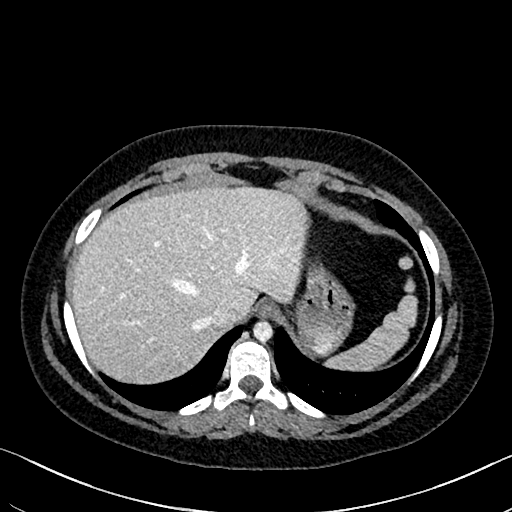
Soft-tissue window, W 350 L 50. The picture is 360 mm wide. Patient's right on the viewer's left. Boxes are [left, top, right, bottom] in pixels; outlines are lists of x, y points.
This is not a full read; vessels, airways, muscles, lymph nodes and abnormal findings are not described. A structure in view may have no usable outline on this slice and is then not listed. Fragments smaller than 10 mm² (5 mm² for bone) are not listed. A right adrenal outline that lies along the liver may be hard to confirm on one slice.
Axial CT image, girl, 9 years old, with contrast.
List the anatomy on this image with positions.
Liver: outline 212,188 277,190 296,196 306,206 311,227 301,277 290,302 278,302 261,291 248,314 240,320 228,308 216,309 209,322 224,328 223,332 190,369 177,377 136,383 109,375 90,359 74,312 74,278 82,247 97,228 127,206 167,194
Right lung: outline 237,327 240,327 241,332 229,346 223,368 215,384 202,397 182,407 176,409 145,407 120,394 106,381 108,378 130,386 153,386 175,380 193,370 224,335
Spinal canal: outline 247,376 255,376 260,380 261,385 259,389 254,392 246,392 239,387 239,383
Esophagus: [257, 303, 272, 318]
Left lung: outline 428,327 421,356 405,380 380,401 352,413 329,413 305,401 286,384 274,356 274,339 277,330 281,329 304,358 322,368 352,374 383,372 403,362 416,349; outline 377,201 386,204 392,210 394,210 415,233 422,248 422,252 424,255 423,258 421,257 418,250 406,237 395,227 387,225 378,216 378,212 376,210
Stomach: outline 312,256 317,257 342,284 354,306 353,324 347,337 336,351 324,357 312,355 301,346 295,317 296,306 306,290 306,262
Spleen: outline 408,276 415,283 412,293 417,298 418,304 415,325 409,328 409,338 406,343 389,359 374,369 343,370 324,365 324,361 332,356 363,343 374,330 382,325 386,314 398,309 399,302 406,295 404,286; [399, 256, 413, 269]
Bones: outline 66,303 71,309 78,337 90,370 85,366 80,359 69,337 64,320 64,306; outline 96,210 99,210 100,213 95,225 81,241 76,242 76,235 82,222 92,212; outline 208,396 211,400 205,408 193,414 182,414 180,412 184,407; outline 244,342 253,342 261,346 267,353 269,358 269,380 273,387 284,396 286,402 284,408 279,408 268,399 256,397 257,392 264,383 252,373 246,374 237,383 238,387 246,395 244,398 235,399 222,409 214,406 216,395 224,392 230,385 231,366 229,362 232,351; outline 289,393 295,395 310,406 318,410 322,415 320,417 315,417 299,410 290,400 290,397 288,395; outline 438,317 441,319 441,327 437,342 429,359 415,376 414,375 420,365 432,328; outline 421,231 428,236 436,249 439,263 437,272 435,272 432,268 422,245 420,239
Skin surface: outline 206,124 297,126 364,138 403,161 452,213 469,238 485,273 491,295 493,329 489,352 476,384 457,410 438,427 402,447 330,467 225,469 179,463 101,437 69,419 46,397 28,364 20,327 24,273 44,226 72,190 119,149 156,132